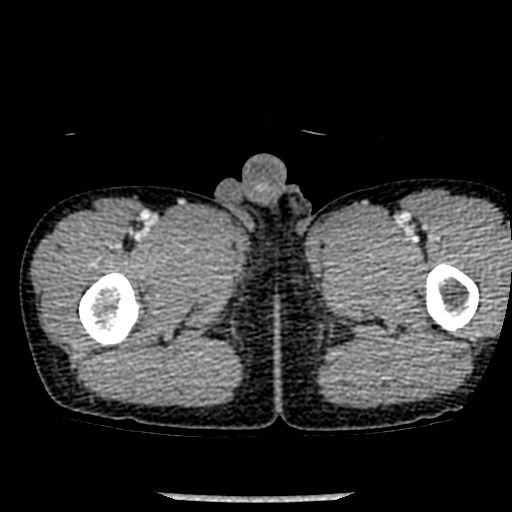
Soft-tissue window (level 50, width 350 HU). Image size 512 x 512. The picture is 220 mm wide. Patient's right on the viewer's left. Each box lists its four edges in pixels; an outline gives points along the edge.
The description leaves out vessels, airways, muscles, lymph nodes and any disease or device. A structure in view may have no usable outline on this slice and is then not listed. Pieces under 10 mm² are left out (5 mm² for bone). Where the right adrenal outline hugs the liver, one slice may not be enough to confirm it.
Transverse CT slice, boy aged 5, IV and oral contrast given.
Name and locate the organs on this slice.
| Organ or tissue | Where |
|---|---|
| Gonad (testis) | outline (227, 178) (236, 180) (242, 187) (243, 193) (241, 201) (234, 206) (229, 206) (222, 203) (216, 195) (217, 187) (223, 180) |
| Bones | outline (114, 272) (121, 274) (129, 282) (138, 305) (138, 313) (136, 320) (122, 340) (103, 344) (92, 337) (83, 326) (79, 315) (79, 305) (83, 296) (97, 281); outline (440, 264) (447, 264) (466, 275) (478, 290) (478, 302) (473, 315) (461, 327) (453, 330) (446, 329) (438, 323) (428, 311) (426, 303) (428, 274) |
| Skin surface | outline (262, 155) (279, 161) (295, 184) (317, 202) (385, 182) (414, 178) (470, 180) (499, 193) (510, 208) (511, 281) (507, 301) (510, 305) (489, 359) (467, 398) (454, 410) (438, 417) (367, 433) (308, 431) (284, 425) (237, 431) (174, 429) (93, 417) (72, 411) (55, 401) (45, 389) (34, 365) (19, 301) (22, 255) (40, 218) (70, 196) (105, 187) (148, 185) (208, 190) (236, 173) (251, 159) |